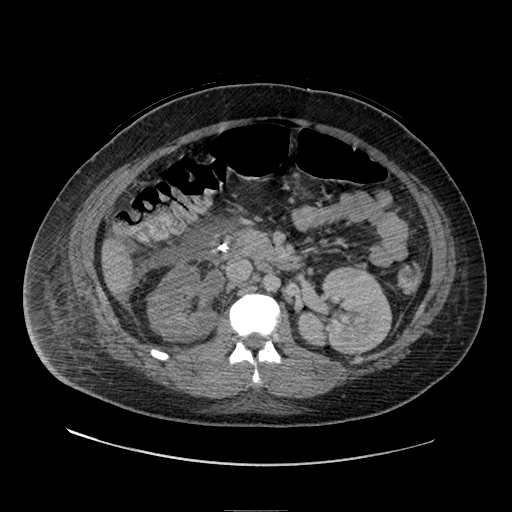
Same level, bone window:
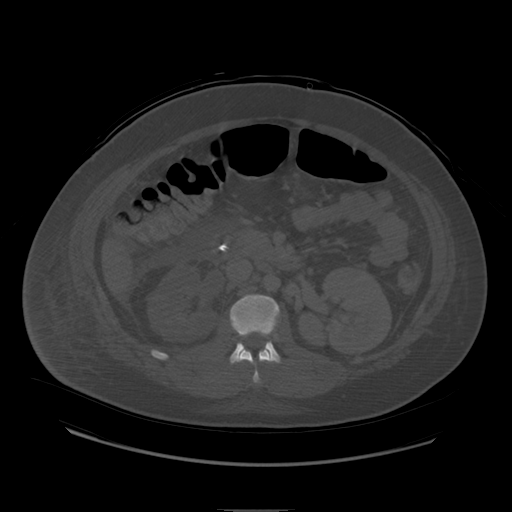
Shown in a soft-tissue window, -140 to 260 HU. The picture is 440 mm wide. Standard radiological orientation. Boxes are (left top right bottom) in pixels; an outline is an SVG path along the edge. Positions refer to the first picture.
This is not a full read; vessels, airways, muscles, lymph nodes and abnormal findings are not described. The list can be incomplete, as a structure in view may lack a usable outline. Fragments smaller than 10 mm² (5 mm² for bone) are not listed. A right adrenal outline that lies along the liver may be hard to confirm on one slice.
Transverse CT slice, boy aged 15, with intravenous and oral contrast.
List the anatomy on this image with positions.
Liver: outline M109 236H114L119 239L128 250L132 259L133 272L131 279L125 293L121 296L115 295L108 288L102 272L101 250L104 240Z; area 11.0 cm²
Large bowel: outline M257 121L305 126L354 144L384 165L390 177L381 184L353 185L317 179L291 165H283L264 179L230 177L196 220L160 242L144 243L114 228L112 215L122 201L142 184L156 178L178 155L203 144L221 130Z; outline M410 256L419 265L421 270V279L417 289L413 293L405 294L398 287L396 276L401 263Z; area 112.3 cm²
Right kidney: outline M180 264H187L196 269L202 293L208 298L216 317L215 326L209 333L187 342H174L160 336L150 325L147 316L150 293L170 270Z; area 29.3 cm²
Duodenum: outline M226 228H241L245 231V235L243 238L244 252L242 255L226 259L223 261H218L213 259L208 254V247L212 235L216 231Z; area 7.7 cm²
Pancreas: outline M250 231H259L271 240L275 253L273 259H260L249 254L246 251L245 239L247 233Z; area 5.2 cm²
Vertebral canal: outline M250 333H258L262 336L263 343L260 347L252 348L247 344L246 337Z
Small bowel: outline M376 188L389 190L394 204L388 210L398 214L407 225L408 254L385 268L372 264L367 256L369 247L381 239V235L369 220L354 223L347 219H339L308 231L298 230L292 220L291 211L298 206H328L339 200L341 192L352 190H365L373 197Z; area 31.4 cm²
Left kidney: outline M341 266L356 267L373 276L391 311V322L385 338L376 346L356 354L343 353L327 343H311L301 336L297 328L298 318L303 312L327 319L336 312L338 306L324 294L322 284L330 271Z; area 40.4 cm²
Bone: (151 350 167 359); outline M247 294L268 296L278 305L279 313L276 318V324L268 334L263 335L257 331H253L244 336L240 335L232 327L230 321V309L238 300Z; outline M239 342L243 345L246 350L250 352L254 361L253 363L247 360H242L233 363L230 362V356L236 348L237 343Z; (253 370 259 382); outline M268 341L271 342L279 356L278 362H269L266 360L260 361L258 358L259 352L264 348L266 342Z
Body surface (skin): outline M245 82H272L340 92L377 106L401 121L435 153L467 203L481 241L487 276L485 307L479 329L464 357L448 374L395 409L365 419L311 427H217L169 421L129 411L66 385L46 368L32 346L22 306L26 262L46 213L70 177L116 132L149 109L209 86Z